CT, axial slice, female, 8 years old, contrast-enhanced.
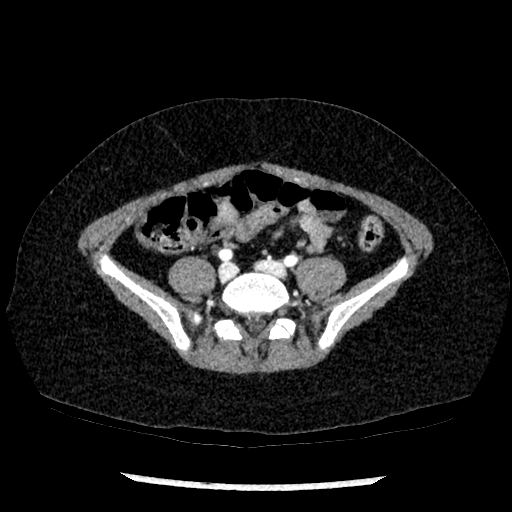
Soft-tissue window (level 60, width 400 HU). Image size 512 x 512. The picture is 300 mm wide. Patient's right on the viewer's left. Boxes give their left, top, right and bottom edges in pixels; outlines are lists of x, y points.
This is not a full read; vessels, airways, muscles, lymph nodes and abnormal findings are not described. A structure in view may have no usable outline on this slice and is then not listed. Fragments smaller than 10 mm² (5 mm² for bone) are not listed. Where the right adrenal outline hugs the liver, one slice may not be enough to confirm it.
Structures:
- Small intestine: outline (252, 167) (298, 184) (332, 190) (345, 197) (347, 209) (334, 226) (322, 253) (308, 253) (307, 237) (296, 229) (290, 229) (275, 241) (271, 239) (274, 230) (292, 211) (277, 199) (265, 201) (239, 216) (231, 237) (227, 238) (230, 228) (220, 210) (216, 190) (227, 177)
- Large intestine: outline (193, 189) (206, 190) (215, 199) (228, 227) (223, 237) (172, 255) (157, 253) (137, 241) (136, 223) (153, 203) (172, 194); outline (271, 201) (277, 201) (287, 208) (289, 210) (289, 213) (279, 221) (263, 227) (251, 239) (242, 243) (238, 243) (235, 240) (235, 227) (237, 221) (242, 216); left=357, top=212, right=385, bottom=252
- Skeleton: outline (104, 255) (107, 256) (116, 267) (134, 283) (162, 298) (176, 309) (182, 329) (189, 340) (189, 345) (186, 349) (180, 349) (176, 345) (169, 329) (158, 313) (151, 306) (119, 280) (102, 271) (100, 260); left=214, top=320, right=241, bottom=340; left=222, top=273, right=288, bottom=312; left=269, top=318, right=295, bottom=339; outline (404, 258) (407, 263) (406, 273) (377, 291) (355, 310) (338, 330) (333, 341) (328, 346) (322, 348) (319, 344) (319, 341) (325, 331) (328, 324) (328, 319) (334, 307) (359, 295) (375, 285)
- Outer skin contour: outline (276, 97) (343, 106) (383, 124) (431, 162) (478, 213) (510, 269) (510, 298) (493, 349) (473, 388) (455, 401) (380, 421) (288, 436) (188, 428) (152, 429) (87, 413) (47, 397) (26, 367) (8, 316) (18, 250) (26, 227) (40, 203) (98, 145) (135, 120) (164, 108) (197, 100)